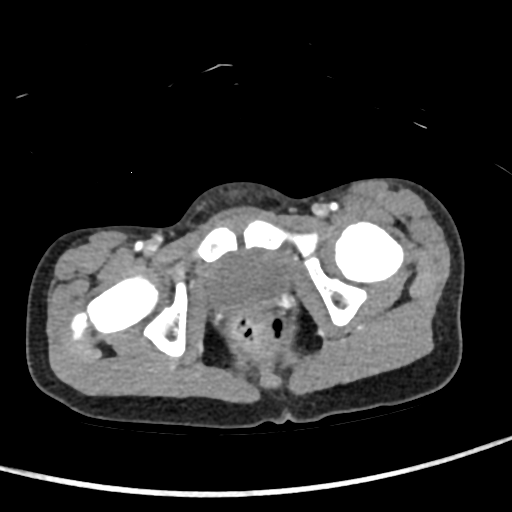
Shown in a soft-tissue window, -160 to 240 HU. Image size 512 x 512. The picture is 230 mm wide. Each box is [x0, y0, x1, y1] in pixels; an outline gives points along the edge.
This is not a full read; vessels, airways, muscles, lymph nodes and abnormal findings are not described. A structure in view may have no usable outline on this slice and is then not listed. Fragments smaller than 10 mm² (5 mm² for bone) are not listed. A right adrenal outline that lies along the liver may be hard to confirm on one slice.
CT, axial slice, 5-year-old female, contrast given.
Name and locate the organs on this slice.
Urinary bladder: outline 245,250 264,250 277,257 289,276 289,291 284,296 275,299 255,301 230,308 217,307 210,291 211,272 225,256. Rectum at outline 266,313 274,313 282,316 287,321 287,328 276,356 267,363 252,363 246,360 236,349 229,337 227,324 231,319 236,317. The uterus and cervix are at [233, 303, 273, 314]. Right proximal femur at [71, 313, 86, 335]; outline 136,278 147,280 154,286 157,292 154,305 142,317 123,328 112,331 101,331 98,329 90,316 89,305 114,286 126,280. Left proximal femur at outline 358,223 373,224 396,241 402,249 401,262 393,272 383,279 352,279 346,276 338,266 336,261 338,239 346,228. The other bones are at outline 180,282 185,287 187,298 185,347 181,355 170,356 159,349 144,334 144,330 165,308 172,305 175,298 176,286; outline 221,227 227,228 234,234 236,240 236,248 234,250 226,251 218,258 208,262 200,256 197,250 210,232 216,228; outline 256,220 271,224 290,236 315,234 317,237 315,246 313,250 305,256 296,243 287,237 275,249 268,249 260,246 252,246 247,248 244,239 244,231 249,224; outline 312,257 317,259 319,266 327,277 330,279 337,279 347,285 359,288 366,294 366,298 350,320 344,325 336,325 332,321 323,298 309,274 305,262. Skin surface: outline 368,178 398,178 425,188 447,210 461,241 464,258 461,356 451,378 436,391 406,403 312,422 206,429 92,418 52,398 34,381 25,349 28,294 41,258 62,236 100,226 164,225 177,219 206,191 227,183 256,183 286,194 306,196.